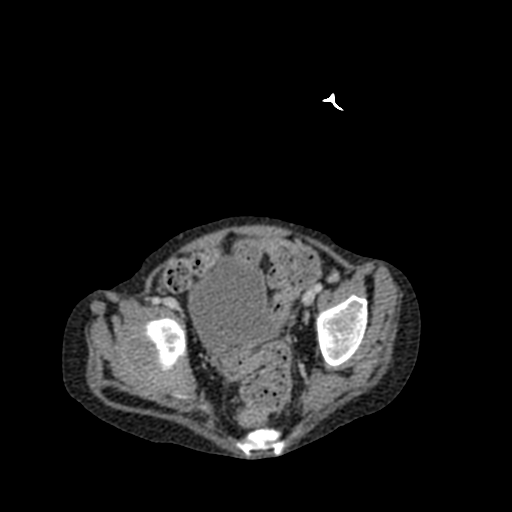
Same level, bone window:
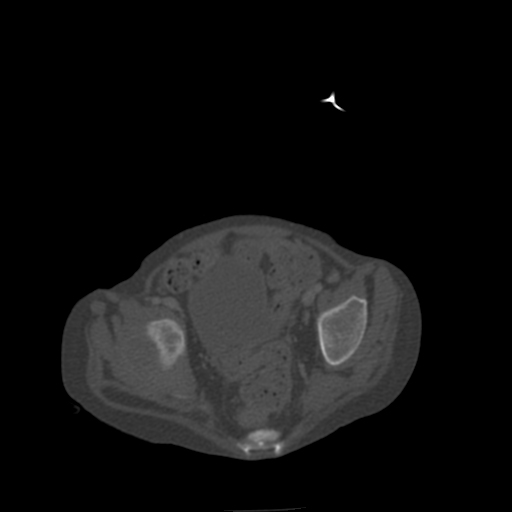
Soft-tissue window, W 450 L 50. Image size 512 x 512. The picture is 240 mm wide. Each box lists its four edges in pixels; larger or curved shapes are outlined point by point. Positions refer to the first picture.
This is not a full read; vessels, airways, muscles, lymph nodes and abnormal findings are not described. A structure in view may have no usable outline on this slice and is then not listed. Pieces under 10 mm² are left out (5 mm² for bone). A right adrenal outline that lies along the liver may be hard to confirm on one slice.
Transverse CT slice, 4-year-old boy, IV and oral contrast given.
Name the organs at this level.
Large intestine, urinary bladder and rectum.
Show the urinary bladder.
Outline (226, 254) (261, 269) (270, 324) (261, 333) (228, 350) (208, 353) (188, 312) (188, 295) (191, 286) (209, 274).
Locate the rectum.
Outline (271, 340) (283, 342) (291, 350) (292, 362) (289, 375) (293, 387) (290, 391) (290, 400) (279, 413) (271, 414) (265, 424) (253, 429) (244, 429) (234, 418) (236, 412) (245, 404) (240, 397) (239, 387) (244, 379) (265, 364) (265, 354) (261, 347).
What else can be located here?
Large intestine: outline (219, 246) (223, 248) (224, 252) (206, 273) (200, 276) (193, 275) (191, 277) (189, 287) (186, 290) (179, 293) (173, 293) (166, 288) (162, 278) (163, 271) (176, 259) (180, 256) (188, 259) (194, 252) (204, 253) (209, 248) (216, 248); outline (275, 235) (293, 241) (303, 251) (315, 249) (322, 276) (299, 292) (291, 305) (283, 333) (251, 348) (251, 357) (259, 351) (262, 353) (261, 365) (237, 381) (228, 381) (217, 373) (206, 356) (225, 353) (264, 333) (272, 323) (269, 302) (275, 292) (268, 287) (266, 279) (272, 267) (268, 256) (265, 253) (261, 264) (255, 266) (232, 256) (230, 247) (237, 238) (246, 237) (257, 241)
Skeleton: outline (164, 318) (173, 320) (183, 331) (184, 336) (183, 353) (179, 355) (168, 368) (165, 369) (160, 362) (159, 350) (156, 344) (146, 333) (146, 326) (150, 322); outline (257, 430) (273, 430) (278, 435) (273, 440) (266, 440) (264, 442) (266, 447) (252, 448) (248, 451) (248, 453) (246, 453) (238, 444) (250, 443) (251, 441) (248, 439) (249, 434); left=272, top=442, right=283, bottom=453; outline (352, 295) (363, 298) (366, 301) (366, 321) (363, 335) (354, 352) (346, 360) (334, 366) (330, 365) (325, 360) (320, 348) (317, 320) (322, 312) (340, 304)
Outer skin contour: outline (235, 216) (264, 216) (306, 226) (349, 250) (390, 264) (406, 278) (417, 300) (420, 334) (413, 368) (400, 391) (380, 409) (310, 443) (281, 455) (258, 459) (218, 455) (143, 439) (92, 414) (72, 396) (62, 372) (64, 331) (74, 308) (88, 295) (126, 279) (150, 254) (176, 235) (208, 222)